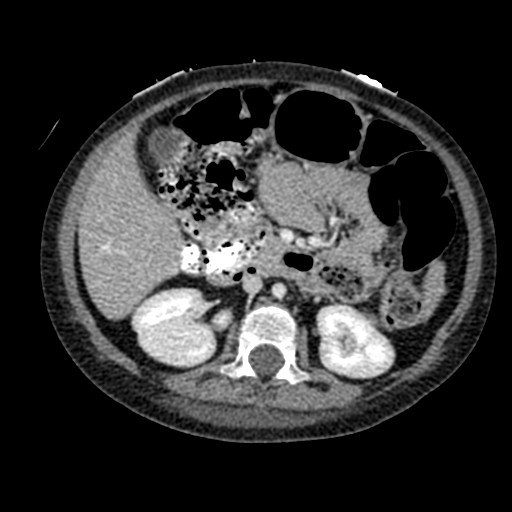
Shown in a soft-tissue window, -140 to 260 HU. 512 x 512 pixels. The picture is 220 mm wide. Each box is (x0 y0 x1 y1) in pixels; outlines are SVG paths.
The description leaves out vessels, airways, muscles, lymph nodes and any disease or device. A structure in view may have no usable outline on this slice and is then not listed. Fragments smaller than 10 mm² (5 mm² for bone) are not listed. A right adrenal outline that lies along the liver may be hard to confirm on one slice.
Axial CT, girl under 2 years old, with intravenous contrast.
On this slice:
| Organ or tissue | Where |
|---|---|
| Liver | outline M134 125H137L134 156L141 181L169 213L179 233V270L144 295L120 318L113 319L96 304L86 287L79 255V225L94 172L114 143Z; 22.6 cm² |
| Right kidney | outline M178 287L195 288L202 292V300L193 313V320L208 324L216 341L215 351L207 360L189 367H173L151 359L137 344L131 326L133 313L145 300L163 290Z; 9.4 cm² |
| Gallbladder | outline M159 126H165L170 128L180 135L183 139V153L180 158L175 162H162L158 160L149 149L148 138L151 132Z; 2.0 cm² |
| Large intestine | outline M228 85L240 88L267 86L276 99L265 137L250 152L235 154L245 167L253 192L267 215L270 232L263 248L255 254L234 265L220 266L208 275L193 277L180 269L181 233L171 213L154 193L155 170L174 166L186 153V137L171 126L170 119L215 88Z; outline M382 115L416 132L436 152L448 174V192L458 215L455 235L441 256L422 269L409 273L411 285L421 295L423 305L414 322L400 328L385 327L381 323L378 313L381 285L364 299L344 301L327 289L319 277L324 265L346 266L368 280L379 274L374 255L384 251L390 230L376 219L370 209L366 196L368 174L356 165V157L367 121Z; 55.5 cm² |
| Duodenum | outline M271 236L284 245L318 253L319 262L315 274L320 285L328 293L326 295L304 291L298 287L291 277L278 273L251 276L225 286L213 285L206 279L221 267L236 266L260 253L266 247Z; 5.7 cm² |
| Spinal canal | outline M261 346H272L277 348L284 358V364L274 374L262 375L257 372L250 363V353L254 349Z |
| Small intestine | outline M268 157L286 163L302 162L365 174L363 198L366 207L376 223L387 230L381 249L370 253L376 268L373 277H367L352 265L328 261L324 256L325 249L349 242L361 231L358 217L336 198L322 196L313 202L324 223L321 231L285 225L269 215L258 195L256 174L259 163Z; outline M439 262L443 263V293L433 314L427 320L422 321L421 315L426 301L422 289L424 278L429 268Z; 15.5 cm² |
| Stomach | outline M301 87L334 92L349 99L358 108L364 126L352 160L341 165L305 161L282 153L272 144V121L280 98Z; 10.8 cm² |
| Left kidney | outline M329 305L351 306L390 341L395 358L384 373L377 377L353 379L330 371L320 362L318 344L321 336L316 314L321 307Z; 8.1 cm² |
| Bones | outline M274 305L287 311L295 323V333L292 340L294 361L300 370L309 374V379L291 383L286 379L276 377L283 367L285 359L282 352L270 343H259L250 350L247 360L254 375L224 376L221 373L222 366L235 359L234 356L240 345L241 328L246 316L259 307Z |
| Skin surface | outline M270 60L346 70L371 78L421 109L450 135L471 163L489 204L496 242L495 286L485 324L468 356L444 382L401 413L367 429L339 437L281 443L229 442L191 435L151 421L116 402L84 375L58 338L46 308L40 275V242L46 209L65 167L90 134L133 96L181 71Z |